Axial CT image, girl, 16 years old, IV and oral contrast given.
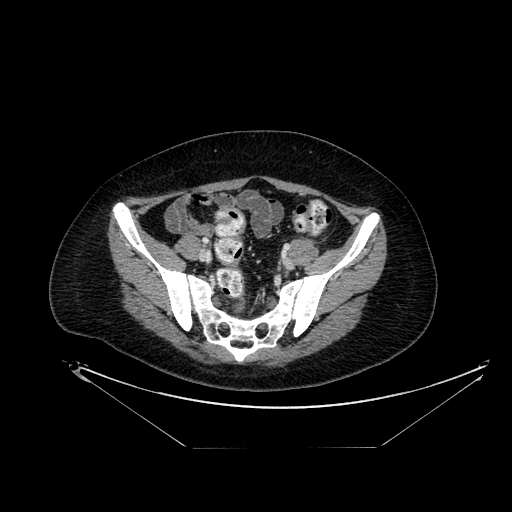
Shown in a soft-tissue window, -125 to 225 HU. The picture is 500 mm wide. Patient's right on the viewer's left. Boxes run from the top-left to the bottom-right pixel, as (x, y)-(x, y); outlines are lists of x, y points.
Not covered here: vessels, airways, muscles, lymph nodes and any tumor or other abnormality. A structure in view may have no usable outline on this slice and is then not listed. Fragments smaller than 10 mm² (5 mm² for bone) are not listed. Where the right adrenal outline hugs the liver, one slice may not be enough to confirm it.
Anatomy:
- Small bowel: outline (248, 188) (255, 188) (266, 197) (277, 198) (283, 205) (282, 222) (273, 227) (263, 239) (257, 240) (253, 233) (250, 224) (253, 216) (251, 210) (231, 205) (218, 207) (214, 201) (205, 205) (195, 200) (187, 205) (187, 211) (194, 220) (199, 223) (212, 223) (214, 232) (211, 236) (180, 236) (167, 233) (163, 224) (163, 213) (178, 196) (187, 192) (208, 191) (224, 191) (236, 196)
- Large bowel: outline (223, 207) (234, 207) (240, 210) (246, 221) (245, 230) (241, 234) (244, 246) (243, 256) (239, 263) (239, 268) (244, 277) (245, 293) (239, 309) (235, 307) (231, 299) (220, 291) (216, 280) (216, 270) (221, 264) (214, 250) (214, 217) (218, 210); (292, 198)-(333, 236)
- Bone: outline (120, 202) (128, 209) (139, 238) (156, 262) (170, 271) (185, 274) (187, 278) (193, 276) (206, 282) (212, 292) (210, 301) (213, 306) (244, 321) (260, 318) (272, 311) (279, 303) (279, 293) (285, 285) (333, 268) (349, 251) (363, 221) (372, 213) (379, 218) (359, 253) (328, 278) (309, 325) (295, 336) (296, 321) (291, 317) (273, 346) (260, 347) (239, 361) (225, 346) (208, 340) (191, 293) (188, 296) (191, 326) (186, 330) (180, 325) (171, 309) (167, 286) (159, 270) (131, 244) (114, 215) (113, 209) with a hole (262, 321) (268, 324) (269, 331) (259, 340) (253, 330) with a hole (222, 322) (231, 328) (231, 334) (226, 338) (216, 331) with a hole (233, 340) (250, 340) (253, 345) (235, 348) (230, 344)
- Body surface (skin): outline (238, 130) (285, 130) (320, 138) (367, 162) (405, 195) (421, 222) (437, 275) (437, 296) (431, 320) (422, 335) (407, 349) (355, 375) (315, 387) (284, 391) (230, 391) (173, 377) (98, 339) (75, 335) (59, 326) (48, 299) (52, 264) (64, 234) (96, 189) (118, 172) (171, 146) (209, 134)